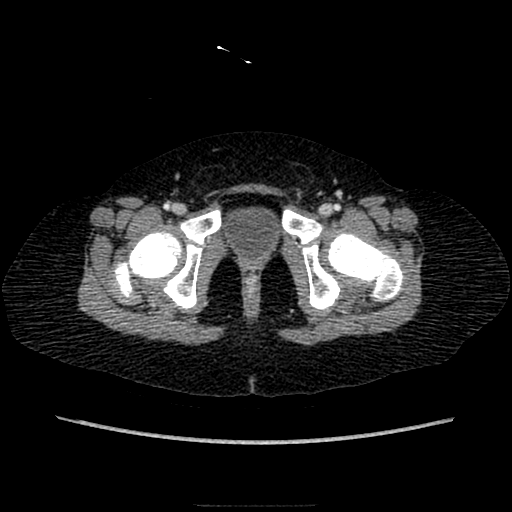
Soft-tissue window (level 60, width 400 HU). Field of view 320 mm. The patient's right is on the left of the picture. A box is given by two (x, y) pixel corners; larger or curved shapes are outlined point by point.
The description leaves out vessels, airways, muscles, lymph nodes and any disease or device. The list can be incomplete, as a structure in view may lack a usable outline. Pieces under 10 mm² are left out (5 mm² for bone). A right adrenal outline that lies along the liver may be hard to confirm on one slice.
Axial CT image, girl, 7 years old, with intravenous contrast.
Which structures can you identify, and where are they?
[{"structure": "urinary bladder", "location": ["(224, 207)-(279, 262)"]},
{"structure": "rectum", "location": ["(246, 274)-(257, 304)"]},
{"structure": "right proximal femur", "location": ["(115, 263)-(130, 296)", "(129, 232)-(180, 278)"]},
{"structure": "left proximal femur", "location": ["outline (345, 234) (359, 239) (382, 254) (390, 256) (395, 261) (401, 274) (401, 283) (392, 297) (386, 300) (373, 300) (371, 296) (375, 287) (376, 281) (374, 279) (354, 277) (334, 269) (329, 257) (330, 248) (338, 237)"]},
{"structure": "other bones", "location": ["outline (188, 244) (200, 247) (201, 255) (197, 272) (197, 289) (195, 293) (196, 302) (191, 307) (185, 308) (178, 305) (164, 291) (164, 288) (168, 281) (176, 275) (185, 265) (187, 257) (186, 247)", "outline (214, 210) (219, 211) (220, 225) (214, 232) (208, 236) (207, 235) (203, 239) (202, 244) (199, 244) (187, 237) (180, 228) (180, 226) (184, 222)", "outline (287, 209) (301, 216) (311, 219) (319, 224) (321, 226) (319, 234) (307, 243) (303, 244) (301, 242) (301, 239) (297, 235) (291, 234) (286, 231) (282, 225) (282, 219) (283, 214)", "outline (314, 243) (318, 248) (318, 263) (324, 271) (337, 282) (340, 290) (333, 303) (323, 309) (318, 309) (309, 302) (310, 283) (308, 280) (308, 274) (302, 249) (305, 247) (310, 247)"]},
{"structure": "skin surface", "location": ["outline (252, 130) (312, 140) (366, 163) (395, 186) (432, 190) (458, 202) (486, 228) (510, 266) (510, 295) (501, 310) (452, 356) (436, 365) (402, 371) (365, 385) (280, 397) (207, 397) (151, 387) (61, 363) (32, 351) (16, 338) (1, 296) (1, 279) (29, 234) (46, 214) (73, 198) (102, 192) (128, 170) (178, 146) (216, 134)"]}]